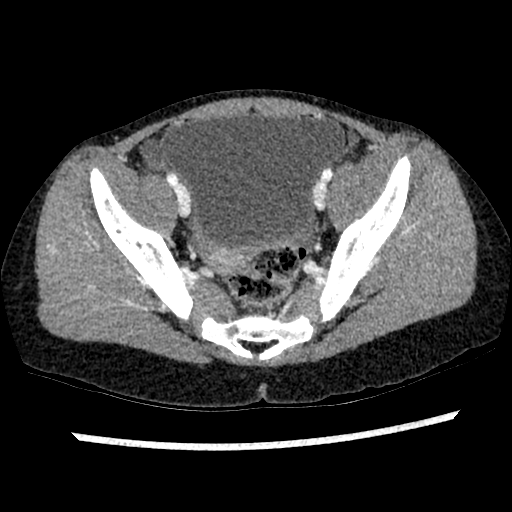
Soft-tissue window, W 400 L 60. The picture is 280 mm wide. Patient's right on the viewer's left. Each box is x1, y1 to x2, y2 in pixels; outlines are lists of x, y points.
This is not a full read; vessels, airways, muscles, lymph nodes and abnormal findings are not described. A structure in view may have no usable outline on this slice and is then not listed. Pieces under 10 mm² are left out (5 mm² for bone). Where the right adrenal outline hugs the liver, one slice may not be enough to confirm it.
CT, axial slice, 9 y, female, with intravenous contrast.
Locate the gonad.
Outline [202, 247, 214, 247, 225, 250, 238, 251, 242, 253, 243, 259, 239, 265, 229, 272, 225, 274, 220, 274, 211, 269, 201, 260, 199, 256, 199, 250].
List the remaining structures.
- Small bowel: outline [144, 138, 155, 138, 157, 140, 159, 152, 167, 166, 166, 171, 153, 171, 144, 164, 139, 150, 139, 143]
- Bladder: outline [243, 112, 334, 118, 358, 135, 357, 142, 327, 165, 314, 184, 312, 200, 319, 232, 319, 239, 314, 244, 276, 243, 243, 250, 216, 245, 198, 235, 192, 220, 190, 192, 165, 159, 160, 137, 170, 124, 179, 120, 222, 118]
- Large bowel: outline [286, 245, 305, 247, 310, 251, 309, 257, 300, 266, 297, 278, 288, 293, 280, 300, 264, 306, 247, 305, 237, 299, 228, 287, 229, 275, 244, 263, 248, 255, 265, 248]
- Bone: outline [94, 168, 102, 174, 122, 209, 135, 222, 162, 237, 182, 272, 185, 287, 191, 297, 192, 307, 186, 319, 178, 316, 146, 283, 108, 235, 99, 218, 91, 190, 90, 174]; outline [301, 315, 309, 320, 313, 328, 310, 338, 287, 347, 276, 356, 268, 359, 260, 359, 259, 356, 265, 350, 276, 345, 279, 342, 277, 338, 267, 341, 238, 338, 236, 341, 252, 355, 247, 358, 236, 355, 225, 346, 202, 336, 201, 326, 207, 317, 212, 318, 219, 324, 227, 324, 250, 316, 267, 317, 281, 323, 288, 323]; outline [404, 156, 409, 161, 410, 173, 402, 214, 348, 299, 333, 317, 323, 321, 319, 299, 340, 237, 350, 224, 360, 219, 377, 201, 395, 165]
- Body surface (skin): outline [246, 89, 288, 90, 319, 96, 413, 126, 446, 150, 479, 186, 510, 233, 510, 292, 496, 335, 486, 344, 413, 379, 302, 404, 175, 407, 115, 394, 40, 371, 28, 364, 20, 353, 1, 298, 0, 267, 1, 257, 18, 221, 45, 179, 74, 147, 88, 138, 188, 98]